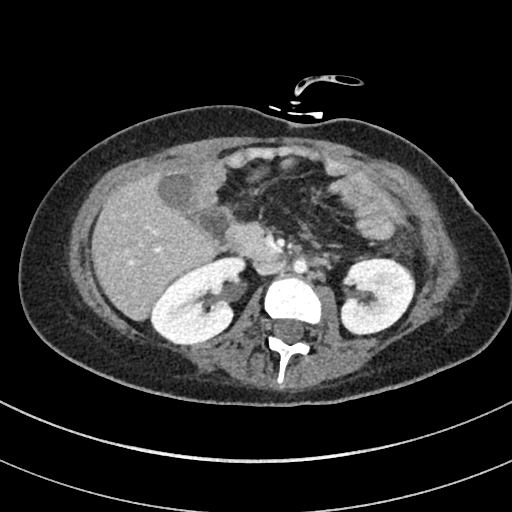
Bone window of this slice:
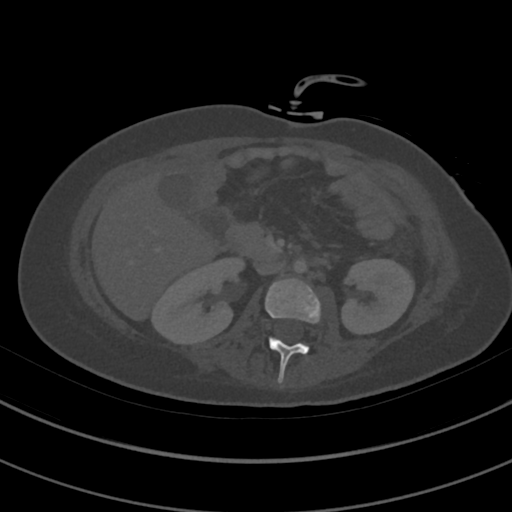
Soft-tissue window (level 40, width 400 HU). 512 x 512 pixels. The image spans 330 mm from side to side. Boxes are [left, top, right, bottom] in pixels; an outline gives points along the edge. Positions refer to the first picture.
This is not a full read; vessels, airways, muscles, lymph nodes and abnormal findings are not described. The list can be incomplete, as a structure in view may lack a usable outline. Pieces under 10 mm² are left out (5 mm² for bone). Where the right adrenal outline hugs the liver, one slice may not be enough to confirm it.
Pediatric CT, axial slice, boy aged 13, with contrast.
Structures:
[{"structure": "liver", "location": ["outline 157,172 162,172 153,188 157,201 168,211 187,220 212,246 215,255 173,279 149,313 142,319 135,319 109,298 100,283 94,262 94,235 102,210 110,198 126,184"]},
{"structure": "right kidney", "location": ["outline 229,257 242,258 245,262 243,269 209,288 205,295 198,297 195,302 207,313 214,309 216,302 225,301 232,311 230,323 219,333 195,343 176,343 163,336 151,320 152,309 162,294 192,270"]},
{"structure": "gallbladder", "location": ["[155, 171, 195, 213]"]},
{"structure": "small intestine", "location": ["outline 286,146 308,148 359,169 371,182 373,194 391,218 393,235 386,239 369,239 362,235 356,226 358,218 354,210 340,203 338,193 327,189 343,175 331,175 321,160 300,155 295,157 297,163 287,169 279,165 287,157 278,154 272,159 254,157 238,168 226,165 225,179 215,191 216,203 200,209 192,218 188,217 195,200 196,165 245,148", "[246, 165, 269, 182]"]},
{"structure": "duodenum", "location": ["[195, 203, 233, 250]"]},
{"structure": "pancreas", "location": ["[231, 222, 279, 260]"]},
{"structure": "left kidney", "location": ["outline 380,258 401,265 411,274 414,281 413,293 406,308 394,322 372,333 355,333 342,321 341,310 344,303 348,299 355,299 359,305 369,307 370,302 375,302 377,299 370,288 350,279 348,271 357,262"]},
{"structure": "bones", "location": ["[265, 279, 320, 323]", "outline 270,337 279,339 288,346 292,346 297,343 302,343 309,347 308,351 305,354 297,352 293,353 289,357 283,371 283,379 281,382 278,381 281,357 278,351 270,348"]},
{"structure": "skin surface", "location": ["outline 217,104 255,109 288,124 311,125 336,118 360,120 389,130 414,144 455,181 510,257 510,319 481,352 463,363 399,389 331,405 261,407 185,401 116,383 60,355 31,326 18,288 24,238 40,202 78,157 108,136 156,116"]}]